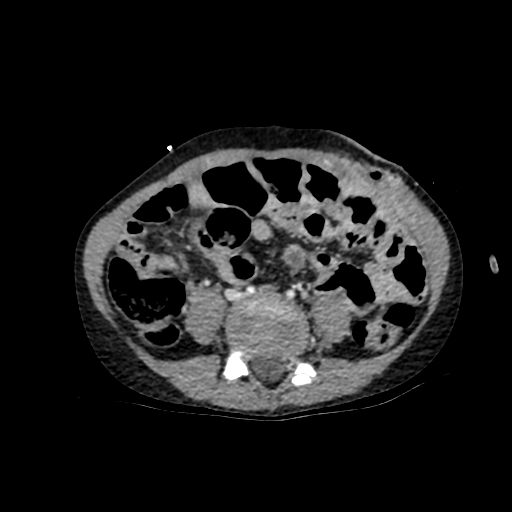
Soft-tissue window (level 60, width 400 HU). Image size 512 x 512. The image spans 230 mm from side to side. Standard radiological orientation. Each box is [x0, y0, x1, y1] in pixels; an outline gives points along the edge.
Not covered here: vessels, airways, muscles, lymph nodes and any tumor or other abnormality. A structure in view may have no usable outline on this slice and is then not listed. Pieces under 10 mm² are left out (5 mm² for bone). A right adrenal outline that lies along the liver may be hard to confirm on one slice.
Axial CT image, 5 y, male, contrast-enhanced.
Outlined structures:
| Structure | Location |
|---|---|
| Small intestine | outline 260,157 291,157 314,162 381,196 423,256 428,273 428,287 423,300 419,303 402,299 386,301 367,313 356,314 341,294 316,293 313,289 316,272 307,261 302,268 286,263 282,258 286,245 294,243 306,250 319,250 356,264 372,262 374,255 363,246 343,249 335,240 315,241 290,232 264,215 260,217 271,228 271,237 260,241 251,236 241,248 251,253 258,266 255,278 245,285 234,285 222,279 214,263 192,243 192,222 206,211 206,207 183,209 163,223 146,227 147,235 142,239 145,247 151,252 172,256 181,267 176,273 142,273 116,249 116,240 130,215 159,189 189,179 213,166 |
| Large intestine | outline 114,256 125,258 139,274 170,274 184,282 187,300 177,319 180,338 175,344 156,347 147,343 117,310 106,286 108,261; [351, 301, 416, 351] |
| Skeleton | [224, 351, 248, 380]; [292, 363, 315, 385] |
| Outer skin contour | outline 246,126 313,128 344,135 407,172 449,220 461,253 459,307 440,350 408,381 383,393 349,403 276,419 254,419 146,397 120,382 97,356 86,334 76,296 74,262 84,227 108,200 176,146 206,132 |